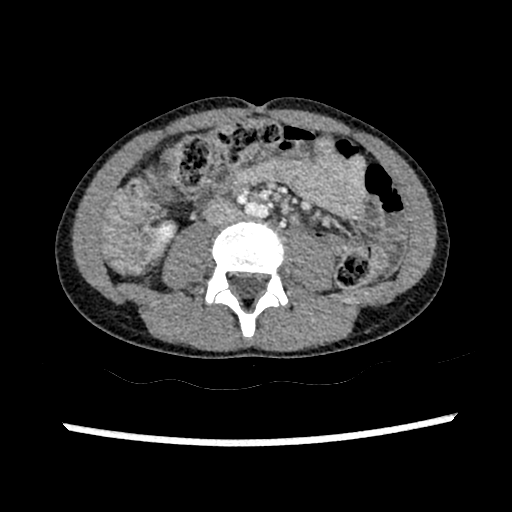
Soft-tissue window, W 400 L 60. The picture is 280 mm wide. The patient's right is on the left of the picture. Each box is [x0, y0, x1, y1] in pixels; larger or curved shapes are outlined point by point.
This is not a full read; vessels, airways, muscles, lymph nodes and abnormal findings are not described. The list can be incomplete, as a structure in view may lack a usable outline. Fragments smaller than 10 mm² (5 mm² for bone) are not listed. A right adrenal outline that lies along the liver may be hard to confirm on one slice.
Pediatric CT, axial slice, girl, 10 years old, contrast-enhanced.
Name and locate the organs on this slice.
Large intestine at outline 256,117 279,123 281,140 275,145 259,148 250,159 240,164 220,165 201,187 175,200 145,244 143,261 149,266 146,274 125,277 110,268 99,249 98,231 114,193 187,134; outline 368,243 378,245 383,252 384,266 379,277 356,289 345,289 338,286 335,283 333,276 336,266 342,256 353,247. The right kidney is at outline 167,220 172,221 174,223 173,234 161,253 154,260 147,262 145,260 145,250 147,244 155,230 164,221. The small intestine is at outline 285,124 349,138 373,154 392,176 401,193 408,221 407,248 394,273 383,276 386,256 376,242 358,243 335,256 327,245 310,236 303,225 347,237 359,232 340,217 306,201 280,181 251,185 236,197 215,201 203,210 193,207 192,195 216,170 239,166 252,160 261,149 279,145 284,138. Skeleton at outline 238,223 269,228 276,234 283,248 283,258 275,272 287,302 263,309 255,317 254,331 249,337 243,334 238,315 228,305 216,303 214,300 211,303 206,301 208,282 217,265 212,254 214,242 223,230 with a hole 226,271 272,275 267,291 259,299 253,313 245,313 227,288. Outer skin contour: outline 211,97 233,97 250,102 296,97 320,102 373,126 419,165 441,200 449,233 449,255 439,290 418,316 381,339 335,353 290,359 206,359 132,345 97,328 75,309 62,288 54,258 58,223 75,187 96,159 129,131 169,110.